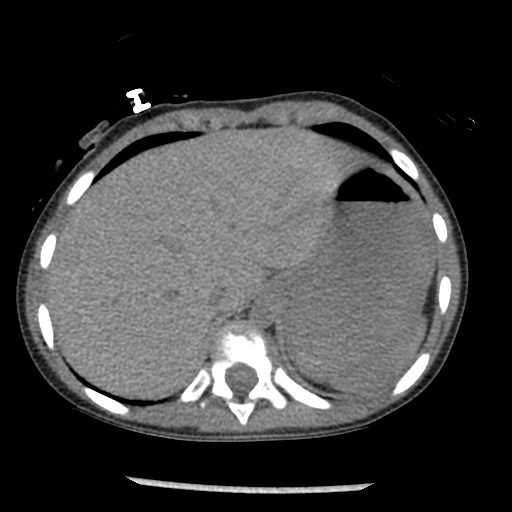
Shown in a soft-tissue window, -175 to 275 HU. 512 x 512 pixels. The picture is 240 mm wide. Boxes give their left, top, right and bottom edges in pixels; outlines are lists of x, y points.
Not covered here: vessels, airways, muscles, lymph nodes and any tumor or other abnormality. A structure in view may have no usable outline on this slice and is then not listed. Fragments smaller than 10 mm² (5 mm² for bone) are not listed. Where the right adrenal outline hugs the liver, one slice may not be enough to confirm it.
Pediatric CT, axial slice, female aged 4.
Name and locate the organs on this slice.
Spinal canal: left=225, top=363, right=257, bottom=395
Right lung: outline (171, 132) (178, 132) (184, 134) (190, 133) (192, 135) (182, 137) (180, 139) (174, 139) (171, 141) (158, 143) (150, 147) (146, 147) (124, 159) (107, 172) (104, 172) (105, 168) (115, 157) (135, 142) (143, 138) (147, 138) (149, 136) (168, 134)
Left lung: outline (332, 123) (347, 124) (365, 133) (371, 137) (387, 153) (388, 158) (384, 158) (375, 152) (362, 147) (348, 139) (344, 139) (342, 137) (330, 135) (327, 133) (322, 133) (316, 130) (315, 128) (323, 124)
Liver: outline (277, 126) (293, 126) (314, 132) (355, 148) (366, 156) (334, 187) (322, 231) (311, 251) (292, 267) (266, 269) (267, 280) (247, 303) (216, 317) (192, 379) (177, 393) (159, 400) (131, 399) (111, 393) (85, 378) (70, 364) (57, 343) (49, 304) (49, 278) (56, 248) (79, 200) (116, 168) (146, 150) (217, 132)
Spleen: outline (422, 320) (426, 322) (427, 326) (415, 355) (399, 377) (386, 390) (376, 395) (367, 396) (341, 391) (331, 386) (336, 380) (350, 374) (374, 358) (394, 350)
Stomach: outline (373, 161) (391, 167) (410, 186) (427, 215) (435, 245) (435, 261) (427, 293) (417, 319) (403, 338) (329, 380) (313, 380) (299, 371) (289, 357) (284, 320) (268, 290) (268, 283) (278, 274) (299, 267) (311, 256) (326, 229) (336, 189) (351, 173)
Bones: left=38, top=305, right=53, bottom=347; left=40, top=235, right=55, bottom=267; left=67, top=172, right=93, bottom=203; left=85, top=388, right=127, bottom=413; outline (201, 370) (204, 370) (207, 373) (209, 377) (209, 382) (197, 398) (193, 400) (184, 401) (182, 399) (182, 394); outline (229, 333) (235, 336) (244, 336) (248, 340) (252, 339) (251, 334) (262, 339) (265, 355) (271, 364) (270, 381) (285, 400) (283, 407) (276, 407) (266, 397) (252, 399) (249, 396) (249, 393) (258, 382) (258, 376) (253, 367) (242, 361) (236, 361) (225, 369) (224, 381) (232, 393) (231, 397) (228, 399) (213, 392) (214, 378) (211, 369) (216, 362) (227, 359) (223, 349) (223, 340); left=229, top=402, right=253, bottom=424; outline (279, 368) (291, 380) (305, 390) (327, 402) (329, 406) (326, 408) (312, 407) (297, 400) (284, 387) (275, 381) (274, 377) (276, 370); left=392, top=150, right=417, bottom=178; outline (423, 354) (428, 355) (428, 361) (423, 371) (410, 386) (399, 393) (394, 393) (394, 390) (398, 382); left=433, top=214, right=446, bottom=241; left=439, top=277, right=450, bottom=312
Skin surface: outline (306, 90) (344, 96) (390, 122) (421, 157) (455, 213) (467, 254) (467, 295) (459, 328) (437, 374) (410, 401) (378, 421) (355, 431) (307, 439) (170, 439) (107, 423) (71, 405) (36, 367) (24, 342) (16, 309) (16, 280) (24, 247) (42, 209) (59, 186) (80, 159) (118, 122) (158, 102) (249, 99)